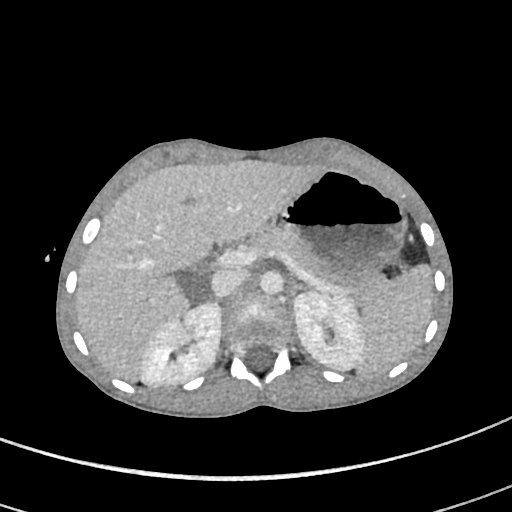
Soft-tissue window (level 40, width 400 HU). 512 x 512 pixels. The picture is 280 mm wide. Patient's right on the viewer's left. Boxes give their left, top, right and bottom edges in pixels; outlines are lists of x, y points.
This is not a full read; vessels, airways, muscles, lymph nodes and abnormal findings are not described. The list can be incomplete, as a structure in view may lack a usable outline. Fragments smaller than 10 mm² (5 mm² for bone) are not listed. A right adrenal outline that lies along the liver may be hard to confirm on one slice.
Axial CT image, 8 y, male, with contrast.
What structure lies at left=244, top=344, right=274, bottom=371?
Vertebral canal.
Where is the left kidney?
Outline (311, 290) (332, 295) (347, 295) (353, 299) (365, 338) (360, 357) (353, 368) (341, 371) (328, 367) (313, 358) (303, 347) (296, 329) (294, 299) (298, 294).
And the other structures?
Liver: outline (245, 159) (286, 165) (325, 164) (327, 167) (248, 233) (228, 243) (214, 244) (212, 251) (198, 262) (176, 268) (172, 272) (173, 280) (189, 306) (181, 315) (158, 322) (147, 333) (139, 351) (139, 379) (136, 383) (114, 377) (87, 346) (77, 319) (80, 266) (108, 209) (126, 188) (160, 168) (227, 164)
Gallbladder: left=174, top=269, right=213, bottom=304
Spleen: outline (420, 263) (429, 266) (433, 283) (431, 312) (423, 335) (414, 349) (395, 365) (374, 375) (358, 375) (356, 366) (367, 340) (362, 308) (376, 300) (392, 279) (404, 275)
Stomach: outline (330, 168) (348, 172) (373, 184) (396, 200) (407, 216) (407, 229) (397, 251) (377, 271) (361, 279) (343, 279) (334, 275) (280, 222) (282, 207)
Pancreas: outline (271, 230) (282, 230) (289, 233) (331, 275) (338, 279) (361, 281) (381, 272) (386, 277) (387, 282) (372, 301) (359, 307) (355, 301) (358, 291) (356, 287) (340, 286) (318, 279) (307, 272) (284, 251) (276, 249) (267, 249) (260, 252) (252, 251) (250, 249) (251, 243) (261, 234)
Large bowel: outline (399, 253) (413, 265) (403, 273) (391, 277) (384, 271) (383, 267) (393, 256)
Right kidney: outline (212, 302) (219, 304) (221, 309) (221, 335) (211, 366) (182, 384) (163, 387) (144, 384) (140, 378) (141, 354) (151, 332) (163, 322) (182, 318) (191, 308)
Bone: left=66, top=272, right=76, bottom=291; left=74, top=333, right=87, bottom=353; left=83, top=219, right=99, bottom=242; left=113, top=380, right=132, bottom=392; left=185, top=378, right=202, bottom=389; left=232, top=359, right=258, bottom=384; outline (284, 350) (287, 354) (289, 367) (281, 374) (268, 380) (267, 378) (273, 370) (279, 354); left=324, top=372, right=342, bottom=381; left=390, top=363, right=405, bottom=376; left=421, top=224, right=433, bottom=244; left=426, top=321, right=437, bottom=340; left=435, top=272, right=443, bottom=289
Body surface (skin): outline (184, 138) (252, 151) (311, 138) (336, 138) (358, 146) (400, 174) (433, 216) (447, 249) (453, 278) (453, 302) (447, 331) (427, 366) (402, 387) (350, 407) (287, 411) (261, 406) (224, 417) (201, 419) (160, 415) (133, 407) (106, 394) (85, 377) (66, 356) (56, 326) (56, 294) (64, 253) (86, 209) (121, 166) (155, 144)